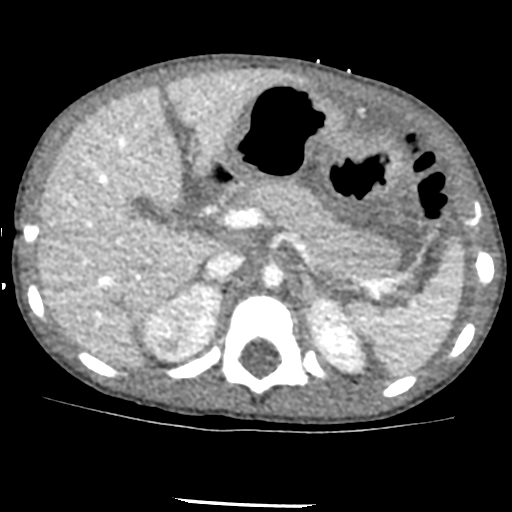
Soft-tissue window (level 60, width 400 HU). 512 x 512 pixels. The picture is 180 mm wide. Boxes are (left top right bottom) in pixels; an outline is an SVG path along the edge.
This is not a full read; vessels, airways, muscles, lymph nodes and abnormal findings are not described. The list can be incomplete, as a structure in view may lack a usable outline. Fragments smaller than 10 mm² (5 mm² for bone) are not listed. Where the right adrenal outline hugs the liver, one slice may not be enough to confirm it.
Axial CT, girl under 2 years old, contrast-enhanced.
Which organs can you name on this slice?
Vertebral canal, liver, gallbladder, spleen, stomach, pancreas, duodenum, small bowel, large bowel, left adrenal, right kidney and left kidney.
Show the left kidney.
Outline M317 296L331 297L340 304L351 328L363 344L368 363L359 373L348 374L340 371L329 363L316 347L308 327L307 312L311 302Z; area 3.8 cm².
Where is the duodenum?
At (209 157 243 193); area 1.1 cm².
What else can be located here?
Vertebral canal: (246 344 273 372)
Liver: outline M240 67L294 72L312 79L316 85L284 79L261 87L249 100L226 154L214 157L208 176L185 186L179 193L176 207L158 216L162 227L210 234L223 243V249L203 263L192 281L160 301L144 316L137 335L146 355L145 363L138 368L118 366L68 336L52 316L44 299L36 246L41 199L47 178L73 131L104 104L161 82Z; area 48.8 cm²
Gallbladder: (160 214 175 226)
Spleen: outline M453 235L459 236L463 242L464 261L460 299L452 327L438 350L423 365L404 375H390L353 328L345 305L353 299L386 308L404 305L438 268L446 242Z; area 9.6 cm²
Stomach: outline M281 82L303 84L321 93L346 114V127L349 129L383 128L393 133L402 150V164L396 181L382 197L363 205L343 202L323 187L312 166L291 179L251 181L240 172L230 157L229 148L246 109L260 90Z; area 16.8 cm²
Pancreas: outline M276 182L299 187L338 222L371 232L392 243L399 253L397 267L389 275L372 280H346L320 271L302 243L262 206L248 198L252 188Z; area 8.6 cm²
Small bowel: outline M402 181L407 184L409 190V215L406 224L399 228L373 227L353 219L339 216L334 213L326 203L328 200H334L344 206L369 208L389 195Z; area 2.4 cm²
Large bowel: outline M407 126L418 130L431 144L443 165L451 188V204L447 215L441 221L429 226L422 223L414 198L401 134L402 128Z; area 3.9 cm²
Left adrenal: (300 272 315 299)
Right kidney: outline M198 282H211L218 286L222 294L213 335L199 351L187 358L167 362L151 356L143 348L140 339L144 320L157 306Z; area 5.7 cm²
Bone: (24 225 38 242); (27 285 43 317); (79 352 116 376); (168 346 220 378); outline M262 295L276 299L289 311L294 321L291 332L301 360L307 352L313 351L325 374L323 377L305 369L307 381L303 385L274 384L260 393L245 384L227 380L222 371L223 355L233 312L242 301L251 296Z with a hole M257 336L272 342L281 356V363L277 368L260 380L237 360L244 345Z; (383 375 415 396); (450 324 474 356); (466 202 481 225); (475 252 494 283)
Body surface (skin): outline M211 53L296 58L385 82L430 107L466 146L485 184L510 251V259L507 260L510 284L487 335L467 366L450 383L417 406L390 418L345 425H286L175 415L111 397L86 385L60 366L29 329L12 285L13 215L22 174L43 132L67 106L113 78L157 62Z